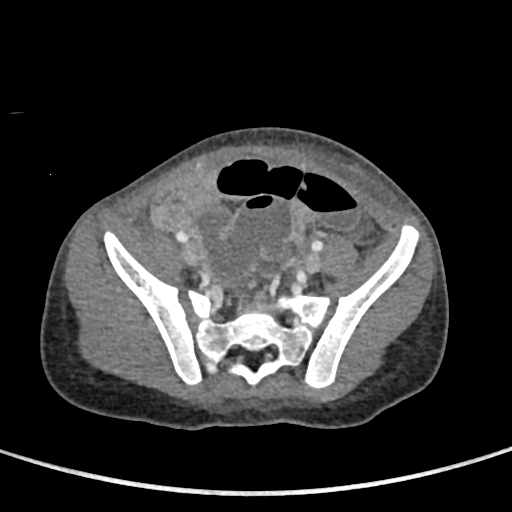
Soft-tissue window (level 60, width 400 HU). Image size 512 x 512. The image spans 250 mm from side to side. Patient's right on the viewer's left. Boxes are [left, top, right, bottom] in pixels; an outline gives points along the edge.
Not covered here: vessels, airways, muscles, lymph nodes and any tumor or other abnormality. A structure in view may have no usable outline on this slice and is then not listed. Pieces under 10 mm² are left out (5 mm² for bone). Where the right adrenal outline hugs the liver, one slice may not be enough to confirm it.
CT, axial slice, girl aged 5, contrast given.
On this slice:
| Structure | Location |
|---|---|
| Small intestine | outline 213,165 219,166 213,181 219,201 193,209 191,211 193,224 189,227 177,230 163,230 156,227 150,216 150,203 156,193 177,178; [290, 200, 310, 217]; about 7.4 cm² on this slice |
| Large intestine | outline 243,157 265,159 274,165 293,164 335,180 371,216 371,232 358,240 346,239 340,231 320,222 301,201 294,198 289,205 291,229 281,239 283,244 290,243 284,263 260,271 238,286 224,286 210,269 193,220 193,211 221,200 215,184 218,172 with a hole 262,243 275,257 274,260 266,261 259,256 257,249; about 30.0 cm² on this slice |
| Skeleton | outline 107,232 112,233 144,269 177,289 177,300 185,314 193,341 193,353 201,377 198,382 189,384 178,374 147,308 111,264 104,241; outline 191,290 203,296 208,293 210,311 206,318 214,324 223,325 244,314 259,313 270,316 279,328 290,330 300,325 305,326 311,333 311,339 301,359 295,365 281,365 251,384 231,369 239,364 255,374 263,364 276,361 280,349 273,342 257,348 233,343 215,364 215,370 210,371 207,364 211,360 198,346 196,335 203,318 194,311 188,293; outline 297,288 300,289 299,293 304,296 328,298 329,303 326,307 323,317 316,326 312,326 306,322 304,323 301,320 302,318 299,314 294,311 291,307 282,307 279,304 279,300 281,298 293,298 296,295 295,291; outline 405,225 413,227 418,233 408,264 371,303 356,324 341,353 333,381 323,387 311,386 305,380 310,358 336,312 339,299 363,285 387,261 398,244 |
| Outer skin contour | outline 256,127 305,130 355,150 389,176 425,215 439,244 449,309 445,350 434,377 420,391 375,418 338,429 292,425 174,429 106,417 67,401 52,387 44,373 40,357 40,325 52,266 71,227 96,202 184,148 215,134 |